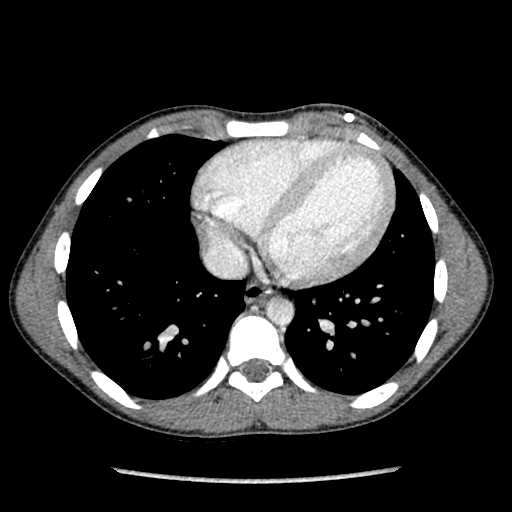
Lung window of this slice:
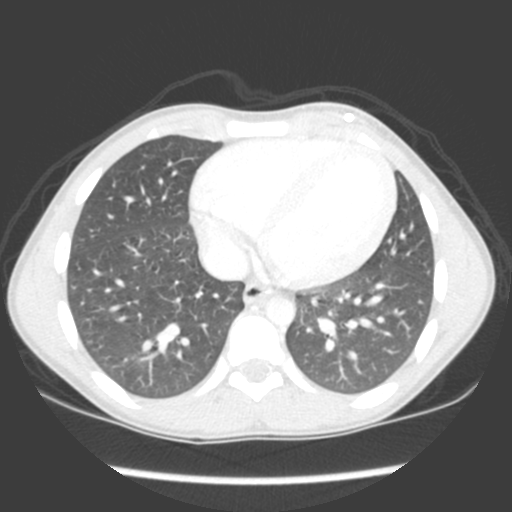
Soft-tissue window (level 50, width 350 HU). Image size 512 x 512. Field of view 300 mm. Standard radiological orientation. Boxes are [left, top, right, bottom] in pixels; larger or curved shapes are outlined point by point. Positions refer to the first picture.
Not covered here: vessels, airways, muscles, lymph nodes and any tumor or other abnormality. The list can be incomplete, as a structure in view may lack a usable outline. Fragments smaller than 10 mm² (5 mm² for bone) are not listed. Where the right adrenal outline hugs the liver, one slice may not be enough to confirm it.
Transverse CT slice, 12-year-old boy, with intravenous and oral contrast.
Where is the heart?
Outline 274,138 358,145 379,152 390,167 395,195 383,234 361,263 326,283 299,288 280,285 245,235 232,225 192,206 194,181 208,160 239,142.
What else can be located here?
- Vertebral canal: outline 250,359 260,359 266,362 268,367 268,373 263,379 250,379 244,375 242,370 243,365 246,361
- Right lung: outline 170,135 221,144 195,171 187,199 188,221 197,243 197,257 205,271 218,280 244,284 241,295 243,308 233,318 219,355 200,381 169,397 144,397 131,393 115,381 84,346 68,302 68,261 74,229 84,203 103,174 140,144 with a hole 172,322 179,326 180,333 164,354 158,354 152,360 150,372 148,364 139,360 143,355 141,344 146,339 153,339 with a hole 181,337 186,337 190,343 187,346 179,344
- Left lung: outline 396,171 413,189 431,237 433,292 429,313 413,349 386,379 357,393 334,391 309,378 296,364 286,345 286,332 296,316 296,295 310,294 311,304 316,306 319,295 327,286 357,270 376,251 396,211 with a hole 342,289 348,291 350,297 340,303 336,298 with a hole 378,294 382,299 369,306 366,302 with a hole 329,310 333,313 331,319 336,324 337,337 330,352 324,348 327,336 320,331 316,320 326,316 with a hole 360,317 369,319 372,326 358,326 350,332 345,323 with a hole 351,350 358,355 354,361 347,355
- Esophagus: outline 253,282 257,282 270,290 268,298 264,301 258,303 247,303 245,301 245,288 248,284
- Bone: outline 63,234 67,235 69,239 69,253 65,267 59,271 54,264 54,253 56,245; outline 60,303 66,305 75,327 76,341 74,346 67,339 58,318 58,306; outline 97,170 100,172 100,174 95,184 87,196 81,202 77,202 76,195 78,190 88,177; outline 95,373 99,373 106,376 119,386 133,402 135,407 126,406 107,394 94,380 93,375; outline 248,316 268,322 275,329 278,344 284,358 292,362 295,370 310,389 307,390 297,385 285,371 282,364 274,364 267,359 253,357 236,365 228,362 227,371 217,384 206,391 201,391 214,374 220,360 227,360 233,328 241,319; outline 230,122 245,122 249,124 283,122 287,125 287,130 281,135 231,135 228,132 227,128 227,125; outline 235,372 241,374 247,381 251,383 261,383 271,374 276,372 281,377 281,383 265,393 260,399 255,400 240,389 233,386 229,382 231,375; outline 385,384 394,384 396,387 393,393 385,400 371,407 354,406 354,403 363,394; [358, 134, 376, 147]; outline 432,321 436,323 435,335 427,352 422,358 419,359 416,354 416,345 424,329; outline 421,196 424,196 428,199 435,211 437,217 437,228 435,230 431,228 425,216 420,199; outline 439,262 442,262 444,264 447,272 447,287 442,299 438,299 434,293 434,275 436,266
- Body surface (skin): outline 314,103 355,108 396,135 463,211 483,241 491,261 493,289 478,327 445,366 404,405 370,425 330,433 250,435 224,439 175,437 141,429 103,411 26,343 10,313 8,296 12,274 24,247 61,187 79,164 106,139 146,114 173,106 201,104 246,112 270,112